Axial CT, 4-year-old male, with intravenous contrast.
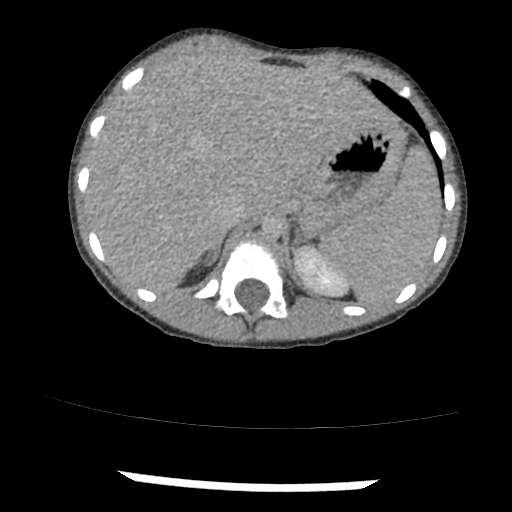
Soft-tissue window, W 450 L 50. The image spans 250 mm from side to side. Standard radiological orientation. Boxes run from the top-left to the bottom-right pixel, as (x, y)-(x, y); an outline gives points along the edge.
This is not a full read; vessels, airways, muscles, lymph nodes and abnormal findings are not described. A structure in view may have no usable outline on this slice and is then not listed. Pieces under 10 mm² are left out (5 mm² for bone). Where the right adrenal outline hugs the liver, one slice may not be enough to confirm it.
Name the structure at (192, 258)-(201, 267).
Right kidney.
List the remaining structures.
Liver: outline (194, 51) (231, 54) (275, 68) (339, 74) (370, 95) (395, 119) (369, 118) (341, 129) (319, 151) (286, 198) (248, 217) (210, 244) (175, 285) (160, 290) (129, 285) (109, 267) (88, 216) (85, 198) (90, 156) (112, 107) (154, 66) (174, 55)
Right adrenal gland: (203, 237)-(224, 265)
Spinal canal: (234, 278)-(269, 311)
Stomach: outline (373, 120) (393, 122) (406, 133) (405, 150) (391, 191) (377, 206) (308, 238) (290, 208) (296, 184) (340, 133) (356, 124)
Left adrenal gland: (290, 227)-(311, 249)
Left kidney: (292, 245)-(349, 297)
Spleen: outline (418, 143) (426, 150) (438, 183) (440, 214) (435, 244) (424, 267) (408, 284) (384, 299) (363, 303) (345, 274) (323, 256) (319, 247) (321, 239) (328, 232) (381, 205) (394, 191) (408, 151)
Left lung: outline (373, 81) (380, 82) (398, 97) (408, 102) (421, 121) (427, 134) (429, 143) (427, 143) (426, 140) (420, 134) (420, 132) (409, 121) (407, 121) (399, 115) (374, 92) (371, 87)
Bones: (78, 168)-(88, 191); (89, 233)-(104, 260); (90, 116)-(104, 137); (122, 68)-(142, 89); (137, 289)-(155, 302); (195, 279)-(218, 297); outline (248, 242) (261, 246) (271, 255) (277, 266) (277, 273) (281, 279) (281, 295) (285, 303) (286, 315) (284, 317) (274, 317) (261, 309) (268, 300) (270, 291) (266, 283) (255, 277) (242, 279) (234, 288) (234, 296) (243, 311) (229, 315) (217, 306) (221, 297) (222, 273) (230, 255) (241, 243); (344, 306)-(364, 315); (396, 284)-(415, 302); (400, 87)-(409, 96); (430, 131)-(445, 158); (433, 236)-(446, 262); (444, 184)-(454, 210)
Skin surface: outline (190, 28) (226, 30) (288, 48) (348, 47) (365, 50) (393, 62) (417, 83) (451, 134) (463, 170) (467, 199) (465, 230) (459, 251) (447, 275) (431, 295) (391, 323) (360, 335) (320, 345) (261, 349) (208, 345) (171, 335) (124, 307) (103, 288) (78, 250) (70, 220) (68, 178) (76, 138) (98, 96) (130, 60) (166, 36)